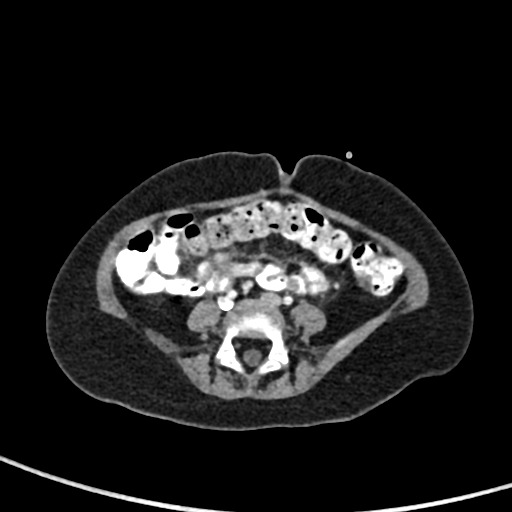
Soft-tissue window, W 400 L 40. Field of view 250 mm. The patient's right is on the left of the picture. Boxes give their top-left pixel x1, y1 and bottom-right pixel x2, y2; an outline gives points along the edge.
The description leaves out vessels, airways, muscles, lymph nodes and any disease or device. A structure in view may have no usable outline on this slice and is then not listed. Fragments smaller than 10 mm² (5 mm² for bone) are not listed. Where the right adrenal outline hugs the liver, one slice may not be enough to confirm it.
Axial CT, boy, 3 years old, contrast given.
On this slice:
The small intestine is at outline [180, 212, 192, 212, 196, 216, 181, 228, 177, 236, 178, 249, 184, 256, 201, 259, 211, 252, 222, 250, 229, 252, 240, 263, 262, 261, 278, 264, 289, 258, 301, 260, 319, 267, 328, 277, 330, 289, 311, 297, 292, 290, 265, 290, 253, 279, 237, 277, 231, 288, 210, 298, 166, 293, 167, 279, 151, 267, 150, 262, 156, 253, 163, 218]; 15.7 cm². The large intestine is at outline [144, 228, 152, 228, 156, 233, 155, 249, 147, 265, 164, 278, 165, 287, 159, 293, 137, 295, 120, 279, 115, 267, 115, 255, 124, 246, 130, 236]; outline [262, 199, 283, 206, 294, 202, 309, 204, 321, 212, 333, 227, 345, 232, 352, 245, 363, 241, 376, 242, 385, 256, 397, 258, 404, 267, 393, 289, 385, 295, 372, 294, 357, 282, 348, 257, 340, 263, 326, 262, 278, 233, 213, 249, 202, 257, 188, 256, 180, 249, 179, 237, 188, 224, 200, 224, 210, 216, 225, 214, 237, 206]; 25.4 cm². The bones are at outline [258, 314, 267, 318, 270, 325, 279, 331, 283, 348, 286, 351, 287, 362, 284, 364, 281, 362, 277, 369, 261, 372, 260, 368, 269, 359, 268, 357, 273, 342, 263, 331, 249, 327, 239, 329, 230, 339, 230, 343, 234, 351, 234, 357, 241, 370, 239, 371, 221, 363, 220, 359, 216, 356, 224, 341, 228, 329, 234, 325, 238, 326, 244, 318, 253, 318]. Skin surface: outline [228, 151, 263, 153, 287, 164, 314, 155, 345, 158, 386, 179, 410, 197, 445, 238, 469, 285, 473, 324, 469, 344, 458, 363, 445, 373, 410, 385, 353, 419, 253, 430, 213, 430, 183, 425, 101, 401, 76, 386, 55, 360, 46, 333, 48, 298, 68, 254, 109, 207, 145, 179, 177, 162].